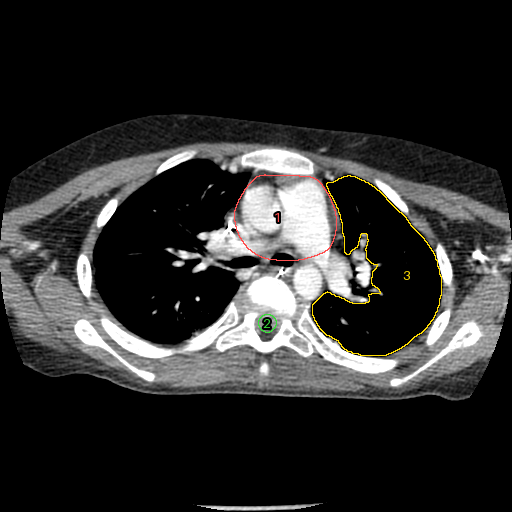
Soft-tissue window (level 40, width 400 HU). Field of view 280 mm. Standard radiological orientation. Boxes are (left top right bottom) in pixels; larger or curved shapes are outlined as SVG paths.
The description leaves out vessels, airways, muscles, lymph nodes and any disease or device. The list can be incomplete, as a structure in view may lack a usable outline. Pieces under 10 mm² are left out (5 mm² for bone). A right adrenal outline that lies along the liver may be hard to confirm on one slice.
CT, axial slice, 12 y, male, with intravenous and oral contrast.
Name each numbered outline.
1: heart
2: vertebral canal
3: left lung
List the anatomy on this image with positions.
Vertebral canal: (258 314 276 332)
Right lung: outline M197 159L208 160L230 174H247V182L240 196L223 215L221 226L195 235L200 248L195 246L190 251L168 245L164 249L175 257L170 264L174 268H181L187 261L194 260L190 270L193 274L221 268L230 272L238 285L221 313L208 325L194 328L188 337L179 341H152L124 325L104 301L96 284L94 248L108 221L134 192L163 172Z; (229 256 254 267)
Left lung: outline M347 175L374 186L406 217L433 251L441 276V295L433 319L407 344L386 355H360L347 351L319 328L312 315V304L327 291L353 303L367 302L368 294L380 292L371 283L372 271L377 265L366 258L367 235L362 233L357 247L349 254L344 252L340 215L326 183Z
Heart: outline M264 174L310 176L322 184L336 215L335 235L327 250L304 259L276 260L261 257L246 247L236 230L234 210L247 185L256 176Z
Esophagus: (276 267 286 277)
Bone: outline M81 319H84L89 322L103 341L122 359L139 370L153 374V379L150 381L138 375L116 356L102 347L84 343L76 335L74 331L75 325Z; (77 255 91 295); (97 200 117 225); outline M104 318H106L131 336L151 346L168 351L170 352V354L162 357H146L127 350L113 339L105 330L102 324V320Z; (158 152 193 172); outline M231 303H233L237 311V322L221 332L209 344L204 347L198 349H189L194 345L193 340L217 322L228 310Z; outline M305 309L316 328L342 350L357 356L392 360L394 364L385 371L363 372L326 359L313 344L311 345L313 351L305 356L286 345H280L269 351H261L248 343L233 345L222 351L216 347L218 339L239 326L244 321V316L250 312L256 314L254 329L262 342H270L285 319H288L300 334L298 322Z; (241 149 313 174); (248 276 295 315); outline M377 181H380L394 191L400 200L406 205L407 211H403L398 207L377 185Z; outline M468 322H473L478 327L481 334L475 343L471 345H462L460 347H456L408 379L402 381L397 385L391 384V381L393 379L401 380L413 374L434 358L448 346L457 331Z; outline M446 311L449 312L447 324L439 337L432 344H429L427 342L428 335L434 322L439 315Z; outline M438 246L442 248L451 267L452 275L448 284L444 281L440 269L436 252Z
Body surface (skin): outline M156 114H203L381 134L419 142L489 167L499 180L510 211V301L491 355L472 390L458 399L433 396L376 400L249 394L162 395L135 391L89 375H47L30 367L20 354L1 301V211L10 187L21 171L63 146L108 126Z